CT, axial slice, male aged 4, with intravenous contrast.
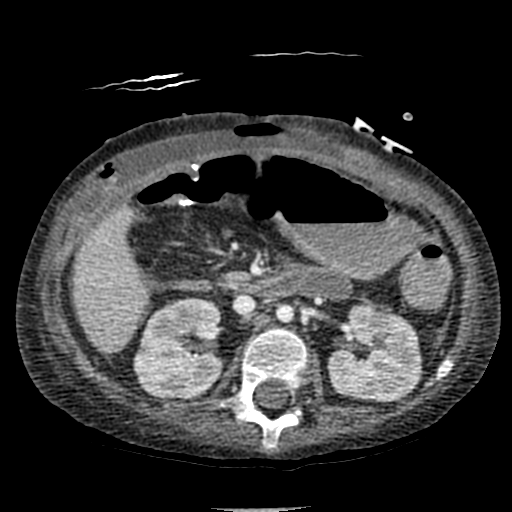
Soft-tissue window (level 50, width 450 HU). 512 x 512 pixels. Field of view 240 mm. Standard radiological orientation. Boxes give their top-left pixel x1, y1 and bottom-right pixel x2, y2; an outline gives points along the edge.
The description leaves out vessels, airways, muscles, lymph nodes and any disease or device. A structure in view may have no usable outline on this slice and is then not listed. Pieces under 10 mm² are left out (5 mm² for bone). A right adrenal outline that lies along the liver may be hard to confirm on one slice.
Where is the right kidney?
Outline [191, 297, 213, 303, 219, 311, 219, 322, 212, 329, 186, 333, 182, 343, 193, 352, 213, 352, 222, 363, 221, 374, 207, 390, 193, 398, 153, 396, 141, 386, 133, 369, 145, 325, 160, 307].
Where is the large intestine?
Outline [230, 152, 283, 154, 323, 164, 367, 184, 427, 227, 440, 240, 452, 268, 449, 289, 441, 307, 434, 313, 426, 313, 406, 303, 398, 282, 401, 263, 373, 280, 355, 277, 338, 267, 309, 258, 293, 247, 273, 223, 256, 219, 236, 204, 146, 206, 133, 199, 139, 188, 166, 173].
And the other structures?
- Spinal canal: outline [267, 380, 277, 380, 282, 382, 287, 388, 289, 395, 287, 402, 284, 406, 278, 409, 267, 409, 258, 403, 256, 399, 256, 392, 258, 386, 262, 382]
- Liver: outline [123, 206, 134, 210, 127, 228, 127, 243, 149, 290, 149, 302, 128, 342, 120, 350, 105, 354, 92, 345, 77, 316, 72, 295, 72, 269, 77, 252, 88, 234, 104, 217]
- Pancreas: x1=222 y1=271 x2=250 y2=286
- Duodenum: x1=175 y1=279 x2=212 y2=292; outline [273, 275, 289, 276, 294, 282, 293, 291, 290, 294, 280, 296, 253, 295, 247, 291, 246, 286, 248, 284]
- Small intestine: outline [286, 256, 292, 257, 299, 263, 327, 266, 342, 272, 351, 282, 351, 295, 342, 301, 302, 295, 298, 292, 297, 281, 294, 274, 284, 264, 284, 258]
- Left kidney: outline [356, 305, 370, 305, 397, 314, 415, 332, 421, 371, 415, 386, 400, 399, 385, 402, 356, 399, 338, 392, 331, 383, 327, 365, 329, 357, 341, 349, 357, 354, 363, 351, 349, 321, 349, 312]
- Bones: outline [271, 330, 284, 330, 296, 336, 305, 348, 305, 361, 295, 373, 297, 384, 294, 387, 284, 379, 269, 375, 253, 389, 251, 400, 254, 408, 270, 421, 285, 414, 300, 412, 297, 423, 284, 427, 279, 432, 277, 444, 274, 447, 267, 447, 264, 444, 264, 430, 258, 423, 237, 419, 230, 410, 222, 408, 220, 403, 235, 397, 242, 390, 245, 352, 251, 342]; x1=438 y1=362 x2=451 y2=377
- Skin surface: outline [209, 112, 266, 118, 311, 115, 347, 121, 354, 132, 377, 137, 390, 152, 411, 154, 447, 183, 470, 208, 495, 264, 500, 292, 500, 324, 495, 344, 479, 378, 437, 421, 411, 435, 366, 449, 298, 460, 215, 460, 158, 451, 116, 439, 68, 415, 37, 387, 18, 345, 16, 296, 30, 241, 52, 195, 80, 162, 119, 134, 163, 118]